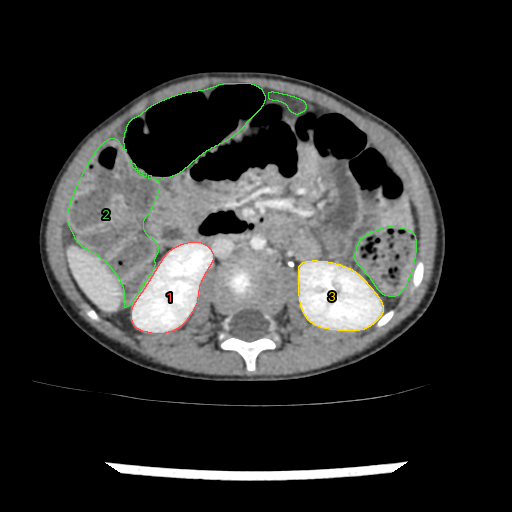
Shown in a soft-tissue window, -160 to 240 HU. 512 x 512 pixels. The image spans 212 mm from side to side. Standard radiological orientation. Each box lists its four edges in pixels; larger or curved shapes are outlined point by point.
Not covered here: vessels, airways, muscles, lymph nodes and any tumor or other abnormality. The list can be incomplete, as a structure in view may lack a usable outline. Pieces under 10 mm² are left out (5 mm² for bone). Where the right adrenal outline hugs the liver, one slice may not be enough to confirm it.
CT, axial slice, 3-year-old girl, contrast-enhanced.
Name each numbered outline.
1: right kidney
2: large intestine
3: left kidney
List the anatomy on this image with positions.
| Structure | Location |
|---|---|
| Liver | outline (71, 244) (85, 250) (101, 261) (116, 278) (122, 294) (121, 305) (117, 311) (105, 311) (96, 305) (82, 290) (67, 260) (67, 249) |
| Large intestine | outline (223, 83) (254, 84) (262, 89) (264, 103) (232, 137) (204, 152) (179, 173) (154, 178) (159, 182) (159, 190) (143, 221) (143, 228) (158, 245) (155, 265) (133, 301) (124, 307) (124, 291) (116, 274) (102, 259) (76, 241) (68, 225) (68, 207) (76, 185) (94, 152) (104, 141) (115, 138) (124, 147) (124, 132) (132, 118) (171, 96); left=268, top=91, right=306, bottom=114; outline (387, 226) (408, 229) (413, 232) (416, 239) (413, 269) (403, 290) (395, 296) (382, 294) (354, 259) (360, 238) |
| Right kidney | outline (187, 242) (201, 242) (213, 253) (213, 260) (199, 286) (193, 311) (181, 326) (172, 331) (151, 333) (136, 328) (131, 320) (134, 302) (165, 254) |
| Small intestine | outline (267, 102) (282, 104) (293, 116) (314, 108) (337, 111) (356, 123) (405, 184) (415, 227) (385, 224) (366, 231) (356, 240) (347, 263) (324, 258) (298, 259) (288, 248) (268, 240) (259, 217) (275, 210) (299, 218) (313, 218) (330, 206) (330, 200) (321, 197) (309, 201) (306, 186) (292, 190) (280, 185) (265, 185) (242, 199) (217, 203) (205, 210) (193, 223) (193, 239) (161, 247) (146, 228) (146, 220) (160, 196) (161, 180) (180, 174) (211, 150) (232, 140) |
| Duodenum | outline (219, 208) (232, 208) (244, 217) (258, 220) (261, 223) (261, 226) (256, 232) (244, 238) (217, 237) (213, 239) (206, 239) (200, 237) (195, 231) (196, 223) (207, 212) |
| Left kidney | outline (312, 260) (340, 264) (359, 274) (381, 300) (381, 316) (370, 326) (359, 330) (329, 329) (310, 322) (300, 306) (298, 266) (302, 262) |
| Bones | outline (230, 338) (235, 338) (245, 342) (252, 342) (262, 338) (267, 338) (275, 344) (275, 347) (272, 349) (261, 350) (255, 357) (255, 368) (253, 370) (249, 370) (247, 368) (245, 359) (237, 351) (231, 349) (224, 349) (221, 346) (223, 342); left=231, top=273, right=248, bottom=291; left=380, top=313, right=391, bottom=323; left=413, top=263, right=423, bottom=285 |
| Skin surface | outline (206, 73) (279, 74) (309, 82) (388, 124) (418, 156) (435, 189) (443, 217) (443, 264) (437, 288) (426, 309) (410, 327) (381, 349) (343, 367) (296, 379) (192, 379) (154, 371) (117, 355) (82, 330) (59, 303) (44, 271) (39, 236) (46, 200) (60, 169) (76, 147) (112, 115) (166, 84) |